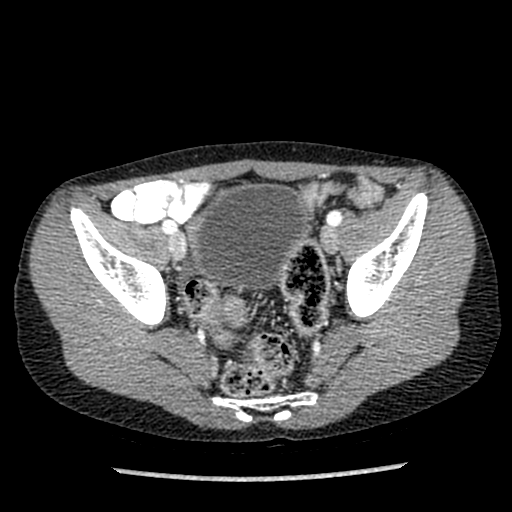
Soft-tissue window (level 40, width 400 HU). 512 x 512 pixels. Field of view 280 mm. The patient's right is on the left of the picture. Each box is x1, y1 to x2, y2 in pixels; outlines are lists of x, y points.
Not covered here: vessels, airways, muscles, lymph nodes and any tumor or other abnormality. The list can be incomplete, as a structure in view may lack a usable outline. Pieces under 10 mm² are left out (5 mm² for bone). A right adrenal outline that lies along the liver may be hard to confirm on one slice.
Pediatric CT, axial slice, 12-year-old boy, with intravenous and oral contrast.
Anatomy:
- Small intestine: outline [161, 179, 182, 182, 204, 181, 212, 185, 194, 212, 199, 215, 191, 230, 191, 246, 184, 226, 167, 216, 154, 223, 145, 223, 119, 219, 112, 211, 112, 201, 120, 192, 135, 188, 145, 182]; about 10.7 cm² on this slice
- Large intestine: outline [193, 277, 206, 278, 214, 282, 222, 298, 227, 294, 234, 295, 242, 298, 245, 302, 248, 318, 244, 324, 232, 329, 235, 335, 233, 351, 226, 352, 216, 348, 212, 344, 205, 327, 189, 317, 182, 298, 182, 286, 186, 280]; x1=248 y1=332 x2=295 y2=376; outline [307, 239, 314, 240, 321, 250, 329, 276, 329, 288, 324, 305, 325, 318, 322, 324, 312, 334, 302, 335, 296, 330, 289, 305, 281, 290, 281, 283, 294, 252]; outline [357, 175, 365, 176, 375, 181, 383, 188, 384, 195, 380, 203, 371, 207, 359, 209, 351, 201, 345, 189, 340, 195, 332, 193, 329, 194, 314, 212, 312, 214, 310, 213, 306, 199, 300, 192, 306, 185, 316, 179, 324, 183, 330, 180, 337, 180, 342, 182, 347, 189, 355, 184, 355, 177]; about 28.9 cm² on this slice
- Urinary bladder: outline [258, 184, 277, 185, 294, 191, 306, 209, 305, 233, 288, 257, 280, 277, 271, 285, 254, 288, 205, 275, 198, 270, 193, 258, 193, 238, 198, 220, 218, 196, 242, 186]; about 27.9 cm² on this slice
- Rectum: x1=220 y1=362 x2=274 y2=397; about 4.6 cm² on this slice
- Skeleton: outline [72, 208, 80, 209, 111, 246, 153, 266, 159, 272, 166, 297, 163, 317, 159, 322, 146, 324, 140, 321, 94, 275, 83, 256, 72, 224]; outline [301, 392, 310, 392, 315, 394, 317, 396, 315, 403, 296, 405, 292, 408, 292, 411, 287, 418, 280, 420, 274, 419, 274, 416, 277, 413, 276, 412, 264, 412, 259, 411, 249, 405, 240, 405, 239, 409, 251, 417, 249, 421, 244, 421, 236, 416, 236, 409, 228, 406, 218, 405, 214, 403, 212, 399, 216, 397, 235, 400, 264, 399, 277, 396, 292, 396]; outline [418, 193, 426, 197, 427, 207, 412, 260, 393, 287, 389, 298, 368, 316, 358, 316, 352, 311, 347, 299, 350, 268, 357, 258, 391, 234, 406, 207]
- Outer skin contour: outline [266, 140, 316, 142, 416, 158, 434, 164, 458, 183, 473, 204, 485, 230, 499, 292, 499, 331, 477, 380, 461, 393, 434, 407, 379, 427, 312, 441, 242, 444, 186, 442, 147, 435, 85, 417, 50, 398, 33, 380, 22, 359, 14, 315, 14, 285, 22, 243, 32, 217, 46, 196, 76, 176, 155, 154, 207, 144]